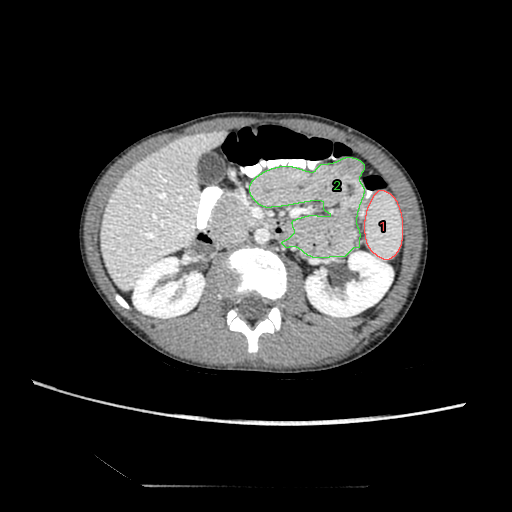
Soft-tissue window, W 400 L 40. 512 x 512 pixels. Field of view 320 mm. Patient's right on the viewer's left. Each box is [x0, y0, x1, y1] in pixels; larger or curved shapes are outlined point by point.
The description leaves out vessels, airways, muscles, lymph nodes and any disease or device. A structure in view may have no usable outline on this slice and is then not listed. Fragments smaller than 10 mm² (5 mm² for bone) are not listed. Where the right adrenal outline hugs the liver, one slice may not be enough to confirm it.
CT, axial slice, boy, 10 years old.
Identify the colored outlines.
1: spleen
2: small intestine
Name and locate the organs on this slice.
Liver: outline 209,132 224,135 215,147 201,153 196,161 195,176 200,198 192,241 187,246 157,256 130,288 122,289 108,270 101,246 102,217 115,186 134,165 150,154 179,138
Gallbladder: [197, 151, 226, 185]
Spleen: [364, 190, 402, 259]
Pancreas: [207, 192, 248, 225]
Duodenum: outline 243,216 253,217 257,219 261,224 254,230 248,229 239,224 234,224 225,228 217,237 216,251 213,256 209,259 202,259 194,253 192,247 196,236 200,231 231,223; [270, 220, 291, 239]
Small intestine: outline 345,157 356,158 364,164 359,177 364,193 356,217 359,247 354,247 345,256 329,257 312,257 295,246 285,247 281,242 294,232 292,220 330,214 323,209 320,200 262,206 250,195 251,181 271,168 292,166 312,172 320,164
Large intestine: outline 207,187 220,187 223,188 224,191 214,201 205,220 205,226 199,227 198,223 202,195 204,189; outline 259,123 287,126 311,136 319,135 342,141 354,154 321,162 312,169 294,165 275,165 248,177 229,162 218,148 235,128; outline 369,173 379,173 384,176 387,180 388,187 378,188 371,193 363,212 363,215 360,219 360,210 366,196 366,188 363,183 362,177
Right kidney: outline 171,255 179,260 178,270 162,276 151,290 153,292 162,286 177,282 179,288 170,299 171,301 176,300 184,294 188,273 196,270 205,278 199,300 191,310 172,317 154,317 139,311 132,301 132,294 138,280 155,261
Left kidney: outline 356,251 367,252 393,268 393,278 388,289 375,304 355,315 333,317 321,313 311,304 306,295 304,286 307,277 310,274 318,275 328,291 338,294 347,282 363,277 348,265 349,256
Skeleton: [116, 295, 128, 308]; outline 273,308 277,308 280,313 279,328 275,328 272,333 262,333 257,339 257,350 254,352 248,351 248,342 246,336 241,332 233,331 230,329 227,322 228,313 231,310 233,310 236,313 236,316 243,321 251,330 253,330 260,322 262,322 268,317 268,314; [229, 248, 286, 299]
Outer skin contour: outline 223,112 302,113 339,122 381,145 403,167 415,185 427,228 427,253 421,281 409,308 395,328 357,359 322,371 292,374 225,371 186,365 161,354 135,335 108,307 91,282 82,260 79,228 84,203 99,174 121,152 142,138 196,118